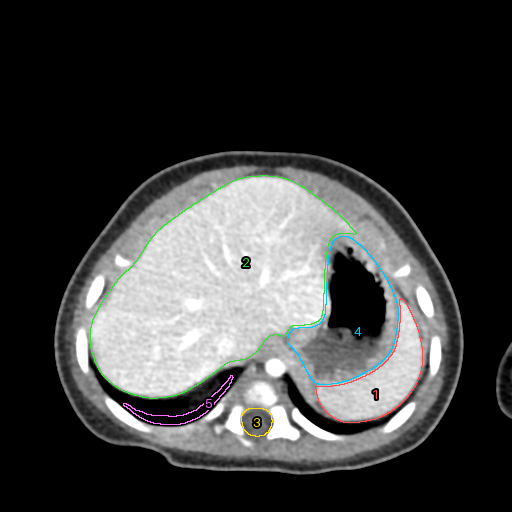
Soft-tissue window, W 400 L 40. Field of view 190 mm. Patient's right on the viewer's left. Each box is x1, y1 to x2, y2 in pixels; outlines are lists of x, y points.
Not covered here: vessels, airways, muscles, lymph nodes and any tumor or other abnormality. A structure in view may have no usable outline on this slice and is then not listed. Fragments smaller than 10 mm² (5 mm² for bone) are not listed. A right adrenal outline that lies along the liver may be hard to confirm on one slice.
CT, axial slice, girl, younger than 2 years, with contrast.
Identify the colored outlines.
1: spleen
2: liver
3: spinal canal
4: stomach
5: right lung
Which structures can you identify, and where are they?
The spinal canal is at outline [248, 408, 263, 408, 269, 411, 271, 414, 271, 426, 268, 432, 264, 435, 250, 435, 243, 429, 241, 415]. Right lung: outline [230, 375, 232, 375, 233, 377, 229, 386, 214, 404, 199, 417, 185, 423, 153, 423, 139, 417, 123, 405, 123, 403, 126, 403, 136, 410, 152, 415, 182, 415, 195, 410, 201, 405, 221, 387]. Left lung: outline [292, 389, 297, 393, 300, 400, 314, 416, 335, 429, 331, 430, 324, 428, 316, 424, 310, 418, 308, 418, 293, 399, 291, 394]. The liver is at outline [260, 175, 282, 177, 299, 184, 330, 206, 356, 232, 339, 233, 329, 241, 321, 318, 311, 324, 293, 325, 283, 336, 270, 335, 251, 356, 226, 363, 197, 385, 176, 395, 142, 397, 113, 385, 99, 371, 90, 348, 92, 319, 111, 287, 164, 224, 225, 184, 238, 178]. Spleen at outline [400, 298, 405, 301, 413, 316, 422, 346, 422, 366, 415, 386, 398, 406, 380, 417, 359, 422, 335, 419, 319, 403, 315, 386, 350, 382, 373, 371, 388, 358, 398, 336]. Stomach: outline [339, 236, 348, 236, 360, 244, 383, 272, 397, 302, 397, 328, 390, 352, 376, 366, 346, 381, 318, 384, 310, 378, 298, 355, 287, 343, 287, 337, 293, 328, 311, 327, 322, 320, 329, 250, 332, 241]. The left adrenal gland is at outline [289, 352, 292, 352, 296, 356, 306, 374, 314, 390, 316, 402, 312, 401, 308, 396, 301, 375, 297, 367, 288, 355]. Skeleton at x1=76 y1=328 x2=87 y2=372; x1=86 y1=275 x2=103 y2=307; outline [107, 398, 115, 402, 149, 430, 140, 430, 122, 421, 108, 407, 106, 403]; x1=115 y1=255 x2=130 y2=266; x1=206 y1=404 x2=223 y2=419; x1=226 y1=406 x2=243 y2=435; x1=248 y1=383 x2=276 y2=405; x1=267 y1=406 x2=299 y2=439; outline [294, 409, 296, 409, 308, 421, 318, 428, 340, 438, 328, 440, 310, 433, 293, 418, 292, 412]; x1=384 y1=403 x2=414 y2=432; x1=394 y1=265 x2=410 y2=276; x1=416 y1=286 x2=433 y2=317; x1=430 y1=336 x2=440 y2=374. Outer skin contour at outline [228, 150, 303, 152, 350, 166, 374, 180, 399, 202, 435, 253, 459, 308, 463, 359, 457, 386, 443, 416, 433, 430, 409, 451, 375, 465, 325, 473, 192, 469, 142, 449, 105, 441, 95, 435, 74, 411, 56, 367, 54, 330, 62, 296, 80, 259, 118, 207, 145, 180, 183, 160]; outline [510, 351, 510, 412, 502, 406, 496, 391, 496, 374, 498, 367, 504, 356].